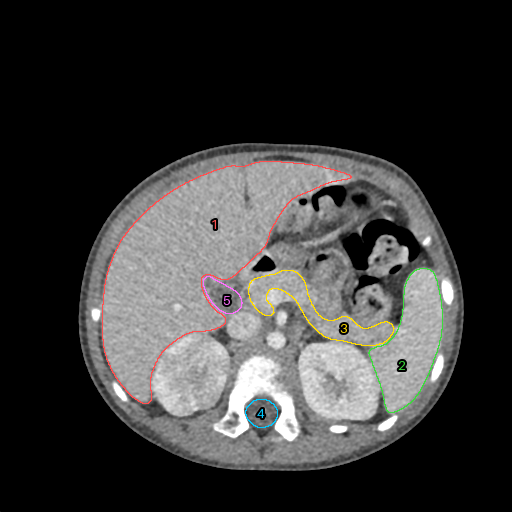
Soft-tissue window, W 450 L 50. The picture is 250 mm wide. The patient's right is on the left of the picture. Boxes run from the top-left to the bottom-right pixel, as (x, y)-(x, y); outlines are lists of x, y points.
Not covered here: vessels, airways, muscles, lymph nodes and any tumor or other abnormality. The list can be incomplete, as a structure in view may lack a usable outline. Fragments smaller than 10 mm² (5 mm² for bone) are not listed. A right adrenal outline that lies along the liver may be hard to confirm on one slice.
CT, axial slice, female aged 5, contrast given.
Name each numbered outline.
1: liver
2: spleen
3: pancreas
4: spinal canal
5: gallbladder
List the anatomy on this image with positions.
- Liver: outline (259, 161) (318, 165) (351, 177) (326, 183) (293, 198) (277, 218) (265, 246) (235, 275) (220, 279) (206, 274) (201, 278) (206, 298) (225, 317) (225, 323) (215, 329) (187, 333) (170, 344) (157, 359) (151, 373) (151, 400) (142, 403) (117, 380) (103, 347) (103, 293) (113, 254) (133, 223) (173, 189) (225, 166) (244, 166)
- Right kidney: outline (198, 333) (210, 336) (226, 349) (229, 356) (227, 376) (215, 403) (197, 409) (189, 415) (176, 415) (168, 411) (156, 398) (152, 389) (154, 373) (160, 359) (170, 347) (182, 338)
- Gallbladder: (203, 276)-(242, 313)
- Duodenum: outline (263, 252) (268, 252) (276, 262) (276, 270) (273, 272) (253, 276) (243, 282) (240, 279) (240, 274) (252, 261)
- Spinal canal: (245, 399)-(277, 427)
- Pancreas: outline (281, 270) (293, 270) (302, 277) (311, 303) (323, 318) (333, 320) (347, 316) (363, 328) (387, 321) (394, 328) (392, 334) (386, 341) (376, 345) (361, 345) (330, 339) (319, 333) (308, 322) (290, 295) (277, 288) (270, 289) (266, 295) (274, 312) (271, 315) (262, 314) (250, 301) (249, 283) (254, 278) (274, 274)
- Stomach: (270, 241)-(306, 266); (346, 188)-(376, 222)
- Large intestine: (277, 182)-(347, 233); outline (377, 216) (388, 217) (406, 225) (418, 236) (424, 251) (418, 261) (385, 280) (384, 286) (393, 296) (389, 314) (381, 321) (362, 325) (351, 313) (349, 291) (355, 276) (338, 239)
- Left kidney: outline (320, 342) (346, 343) (362, 352) (378, 386) (377, 407) (370, 417) (328, 418) (308, 406) (301, 386) (299, 357) (308, 345)
- Small intestine: (300, 249)-(348, 318)
- Spleen: outline (419, 268) (430, 269) (437, 280) (442, 308) (441, 337) (418, 394) (403, 408) (388, 412) (368, 352) (385, 344) (396, 332) (402, 315) (406, 280)
- Skeleton: (92, 309)-(99, 319); (114, 383)-(126, 400); outline (254, 356) (269, 359) (278, 368) (271, 382) (291, 398) (298, 429) (296, 436) (291, 440) (286, 439) (276, 430) (275, 425) (282, 409) (275, 399) (265, 391) (254, 394) (244, 404) (243, 412) (248, 423) (247, 429) (235, 437) (231, 437) (214, 428) (228, 410) (230, 395) (241, 366); (330, 425)-(346, 432); (378, 416)-(396, 430); (431, 355)-(443, 380); (441, 280)-(453, 303)
- Outer skin contour: outline (251, 142) (338, 147) (393, 163) (412, 178) (425, 196) (449, 243) (459, 273) (463, 296) (461, 341) (452, 373) (441, 395) (426, 415) (401, 437) (373, 453) (341, 465) (307, 470) (228, 469) (175, 455) (136, 433) (113, 412) (96, 388) (82, 353) (78, 326) (82, 277) (92, 244) (113, 209) (142, 180) (179, 158) (216, 146)